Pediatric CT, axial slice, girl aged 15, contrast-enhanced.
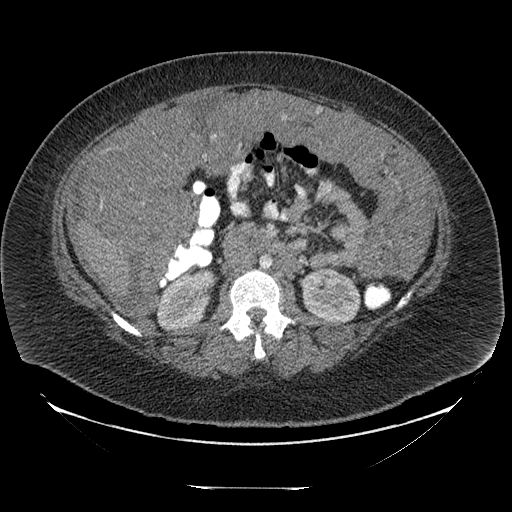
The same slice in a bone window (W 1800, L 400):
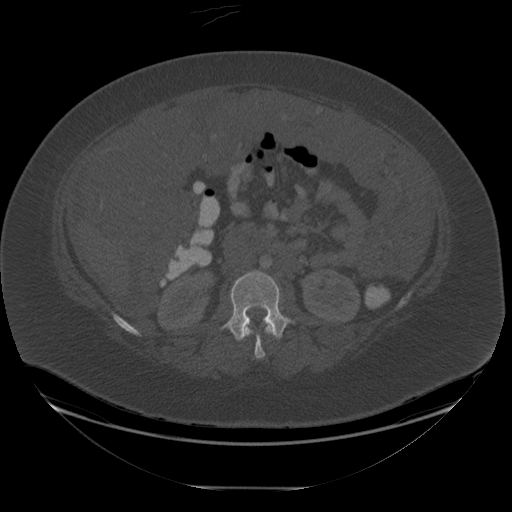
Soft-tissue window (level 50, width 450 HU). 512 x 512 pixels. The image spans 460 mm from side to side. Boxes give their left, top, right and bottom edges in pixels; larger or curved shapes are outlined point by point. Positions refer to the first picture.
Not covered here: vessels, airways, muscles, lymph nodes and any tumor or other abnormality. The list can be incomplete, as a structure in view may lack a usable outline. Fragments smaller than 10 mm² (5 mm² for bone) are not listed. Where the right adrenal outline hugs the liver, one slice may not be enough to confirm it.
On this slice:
Liver: outline (79, 217) (124, 249) (130, 278) (129, 293) (126, 298) (117, 295) (106, 287) (80, 254) (75, 238) (75, 223)
Right kidney: outline (205, 268) (214, 273) (217, 281) (209, 290) (211, 295) (200, 319) (196, 323) (185, 327) (173, 330) (163, 329) (157, 319) (157, 310) (166, 286) (189, 271) (195, 272)
Large intestine: outline (196, 179) (203, 180) (217, 189) (221, 214) (212, 228) (214, 231) (214, 238) (210, 246) (212, 259) (206, 266) (189, 269) (161, 285) (161, 277) (176, 247) (185, 241) (197, 226) (201, 196) (195, 194) (191, 189) (191, 185); left=363, top=281, right=393, bottom=310
Duodenum: outline (250, 220) (254, 221) (258, 225) (260, 232) (264, 236) (277, 242) (287, 243) (288, 246) (295, 250) (297, 253) (294, 255) (288, 255) (278, 252) (257, 252) (249, 243) (243, 241) (235, 241) (224, 245) (221, 244) (224, 234) (230, 226) (242, 222) (247, 222)
Small intestine: outline (265, 129) (273, 131) (283, 143) (299, 142) (311, 147) (320, 157) (321, 171) (330, 181) (348, 190) (366, 213) (369, 221) (363, 251) (355, 266) (310, 268) (309, 260) (292, 245) (294, 239) (301, 238) (307, 241) (305, 249) (309, 254) (341, 250) (342, 246) (329, 234) (333, 224) (343, 220) (334, 205) (321, 202) (307, 209) (300, 220) (292, 224) (262, 216) (262, 209) (270, 198) (277, 199) (279, 208) (291, 203) (295, 196) (295, 182) (299, 182) (311, 195) (319, 184) (315, 175) (304, 173) (277, 149) (267, 154) (276, 170) (273, 185) (267, 186) (257, 166) (247, 189) (240, 194) (249, 205) (250, 214) (236, 217) (229, 211) (229, 195) (225, 188) (229, 168) (260, 140)
Spinal canal: left=247, top=306, right=266, bottom=322
Left kidney: left=303, top=267, right=359, bottom=323
Skeleton: outline (113, 314) (119, 316) (131, 325) (139, 332) (139, 335) (132, 333) (120, 326) (115, 320); outline (255, 270) (263, 272) (274, 280) (280, 292) (278, 303) (280, 313) (293, 322) (291, 321) (286, 325) (279, 338) (265, 331) (266, 324) (263, 318) (266, 315) (266, 310) (260, 306) (253, 306) (246, 311) (250, 318) (248, 327) (253, 332) (242, 339) (238, 340) (227, 327) (221, 328) (232, 315) (233, 306) (230, 299) (230, 291) (235, 280) (247, 272); left=254, top=334, right=265, bottom=358; left=399, top=299, right=405, bottom=305
Outer skin contour: outline (238, 50) (311, 54) (365, 70) (412, 97) (452, 137) (476, 172) (490, 201) (502, 266) (502, 324) (491, 355) (477, 371) (391, 409) (353, 421) (315, 427) (213, 427) (176, 423) (134, 413) (95, 397) (23, 359) (2, 296) (0, 239) (11, 196) (37, 148) (78, 103) (122, 76) (175, 58)